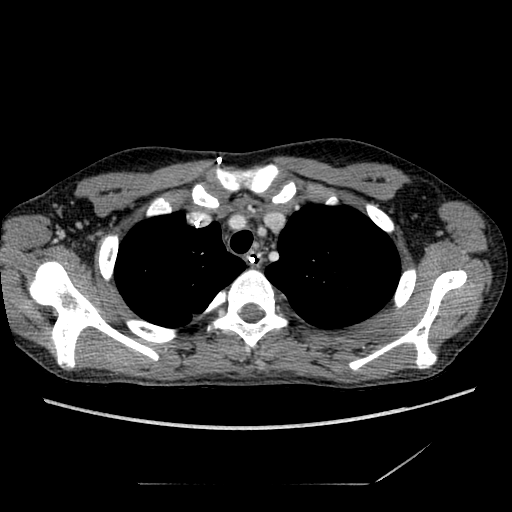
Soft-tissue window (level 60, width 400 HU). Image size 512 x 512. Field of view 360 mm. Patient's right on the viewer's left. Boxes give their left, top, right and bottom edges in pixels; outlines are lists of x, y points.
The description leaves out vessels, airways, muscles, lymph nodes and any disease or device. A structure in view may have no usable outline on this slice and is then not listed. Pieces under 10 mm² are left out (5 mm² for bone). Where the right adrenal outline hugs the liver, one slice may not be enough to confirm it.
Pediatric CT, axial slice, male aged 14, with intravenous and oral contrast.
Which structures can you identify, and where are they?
- Spinal canal: left=240, top=304, right=262, bottom=321
- Right lung: outline (175, 212) (182, 213) (185, 224) (196, 230) (217, 223) (225, 251) (242, 260) (245, 266) (202, 311) (192, 311) (191, 318) (182, 325) (167, 327) (145, 319) (126, 302) (116, 283) (114, 269) (120, 245) (136, 226)
- Left lung: outline (309, 204) (333, 208) (346, 206) (356, 210) (383, 232) (395, 248) (399, 259) (397, 284) (391, 296) (374, 313) (360, 321) (340, 327) (319, 327) (309, 323) (296, 312) (286, 294) (266, 276) (266, 269) (280, 258) (280, 233) (292, 215)
- Esophagus: left=244, top=249, right=264, bottom=266
- Bones: outline (46, 262) (60, 264) (73, 286) (110, 327) (152, 349) (157, 359) (131, 348) (96, 327) (86, 326) (75, 341) (73, 366) (64, 362) (59, 363) (51, 333) (58, 312) (51, 305) (39, 303) (30, 293) (30, 286) (38, 268); left=98, top=236, right=117, bottom=279; left=127, top=320, right=174, bottom=342; left=148, top=198, right=171, bottom=215; outline (198, 184) (208, 194) (217, 200) (218, 205) (216, 207) (199, 205) (194, 202) (192, 192) (195, 186); left=206, top=292, right=225, bottom=311; outline (250, 270) (259, 272) (269, 283) (273, 292) (274, 313) (286, 321) (285, 325) (267, 331) (253, 346) (247, 344) (233, 330) (224, 330) (214, 326) (214, 322) (228, 312) (228, 293) (232, 285) (240, 276) with a hole (252, 301) (258, 304) (266, 312) (266, 315) (257, 323) (248, 324) (236, 313) (245, 303); left=219, top=165, right=277, bottom=192; outline (290, 182) (292, 182) (295, 187) (294, 194) (285, 202) (275, 203) (272, 200) (272, 198) (277, 195) (283, 189) (284, 186); left=327, top=196, right=335, bottom=203; outline (455, 270) (465, 272) (466, 280) (458, 288) (448, 290) (444, 294) (440, 301) (438, 311) (430, 324) (427, 344) (435, 356) (435, 360) (431, 364) (420, 367) (416, 362) (418, 351) (415, 344) (413, 342) (402, 342) (356, 369) (350, 367) (351, 362) (367, 357) (413, 329) (420, 322) (427, 309) (429, 297) (436, 279) (447, 271); outline (368, 205) (373, 206) (383, 212) (390, 220) (393, 228) (387, 231) (375, 223) (368, 214); left=395, top=270, right=416, bottom=307
- Skin surface: outline (324, 138) (365, 142) (423, 168) (477, 205) (499, 229) (510, 260) (505, 285) (483, 327) (442, 373) (419, 383) (353, 391) (279, 385) (156, 389) (128, 383) (70, 383) (44, 371) (21, 352) (1, 296) (0, 282) (1, 222) (13, 208) (90, 164) (122, 150) (161, 146) (249, 152)